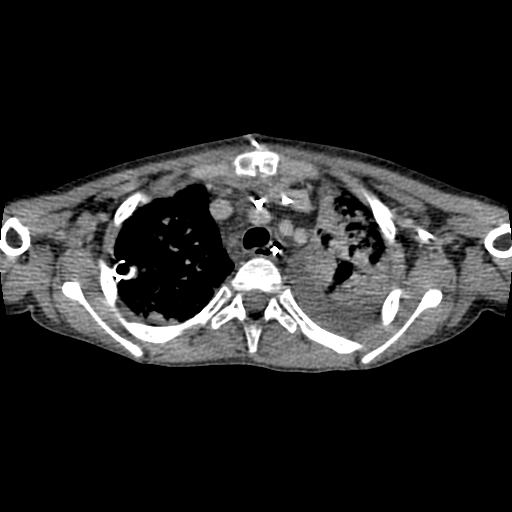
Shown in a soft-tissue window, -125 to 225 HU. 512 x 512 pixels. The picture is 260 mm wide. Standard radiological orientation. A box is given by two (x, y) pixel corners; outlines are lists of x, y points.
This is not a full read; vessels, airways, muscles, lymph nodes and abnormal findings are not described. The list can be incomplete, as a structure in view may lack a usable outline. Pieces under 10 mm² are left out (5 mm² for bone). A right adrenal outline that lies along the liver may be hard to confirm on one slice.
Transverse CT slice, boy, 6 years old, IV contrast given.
Structures:
The vertebral canal is at (243, 291)-(265, 313). The right lung is at outline (193, 185) (205, 189) (209, 214) (233, 267) (213, 289) (208, 301) (197, 312) (181, 320) (166, 317) (154, 309) (136, 311) (122, 298) (118, 285) (122, 280) (135, 279) (140, 271) (134, 264) (124, 273) (117, 270) (126, 261) (115, 255) (118, 235) (137, 210). Esophagus at (252, 239)-(283, 257). Bone at (0, 218)-(29, 256); outline (66, 282) (77, 282) (84, 299) (95, 314) (114, 333) (135, 345) (140, 350) (141, 354) (136, 355) (131, 352) (102, 327) (83, 304) (76, 299) (68, 297) (62, 291) (62, 286); (100, 264)-(116, 305); (115, 194)-(142, 224); outline (223, 287) (226, 287) (228, 289) (230, 293) (229, 296) (205, 322) (198, 322) (185, 327) (178, 334) (164, 342) (150, 342) (137, 337) (124, 325) (120, 319) (121, 318) (127, 323) (139, 323) (153, 327) (180, 325) (197, 315); outline (238, 295) (241, 298) (241, 303) (245, 312) (244, 317) (240, 319) (237, 316) (234, 316) (221, 323) (216, 328) (214, 328) (212, 326) (212, 319) (230, 305); (233, 258)-(280, 290); (235, 151)-(278, 175); (247, 326)-(259, 351); outline (286, 290) (289, 290) (297, 306) (316, 325) (330, 333) (355, 342) (359, 344) (360, 347) (347, 353) (340, 353) (310, 338) (304, 333) (297, 322) (295, 323) (295, 329) (292, 332) (276, 317) (272, 316) (266, 319) (264, 313) (270, 301) (274, 299) (283, 313) (294, 321) (296, 320) (280, 300) (280, 296); outline (431, 289) (438, 290) (441, 293) (441, 299) (439, 302) (435, 306) (423, 309) (396, 339) (378, 354) (368, 361) (364, 362) (362, 360) (366, 355) (386, 343) (406, 324) (417, 309) (426, 292); outline (368, 198) (372, 200) (377, 200) (390, 213) (391, 215) (389, 218) (394, 227) (394, 233) (391, 239) (386, 236) (376, 220); (382, 289)-(400, 324); (484, 224)-(511, 258). Body surface (skin): outline (246, 134) (270, 135) (366, 152) (497, 201) (510, 212) (510, 300) (498, 311) (484, 315) (454, 337) (384, 365) (321, 372) (278, 371) (248, 365) (173, 367) (141, 363) (51, 331) (12, 311) (1, 300) (1, 211) (14, 198) (53, 188) (129, 160).